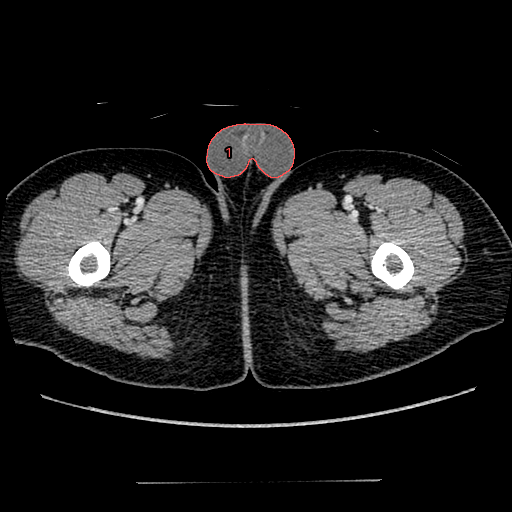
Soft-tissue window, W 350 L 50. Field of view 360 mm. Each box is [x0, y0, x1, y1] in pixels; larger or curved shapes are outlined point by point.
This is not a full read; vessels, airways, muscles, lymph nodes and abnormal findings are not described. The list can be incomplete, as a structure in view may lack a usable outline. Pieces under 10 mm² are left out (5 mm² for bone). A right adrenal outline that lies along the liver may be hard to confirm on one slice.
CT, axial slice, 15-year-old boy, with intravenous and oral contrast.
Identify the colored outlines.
1: gonad (testis)
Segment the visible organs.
- Gonad (testis): outline 244,123 270,124 288,135 294,148 293,163 288,171 278,177 270,177 252,158 238,175 224,177 209,169 206,156 211,139 223,128; about 19.2 cm² on this slice
- Skeleton: [67, 242, 110, 286]; [371, 242, 414, 288]
- Outer skin contour: outline 242,123 265,123 279,128 290,139 300,160 338,150 393,150 429,158 458,174 481,196 510,235 510,295 500,321 400,373 368,383 322,391 275,390 252,379 205,393 139,389 69,365 45,351 23,345 15,338 1,295 0,240 1,216 10,192 19,182 59,156 92,148 157,148 202,164 213,137 228,126